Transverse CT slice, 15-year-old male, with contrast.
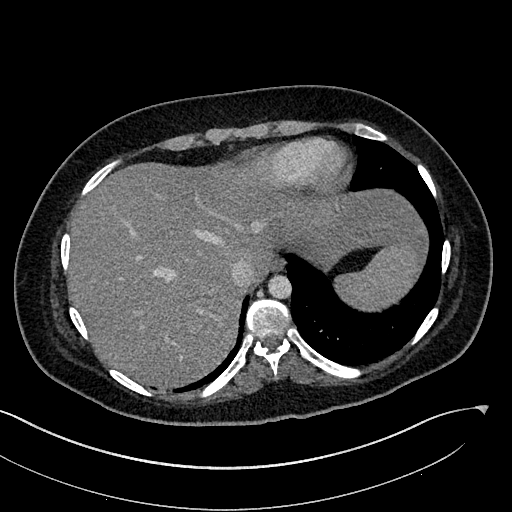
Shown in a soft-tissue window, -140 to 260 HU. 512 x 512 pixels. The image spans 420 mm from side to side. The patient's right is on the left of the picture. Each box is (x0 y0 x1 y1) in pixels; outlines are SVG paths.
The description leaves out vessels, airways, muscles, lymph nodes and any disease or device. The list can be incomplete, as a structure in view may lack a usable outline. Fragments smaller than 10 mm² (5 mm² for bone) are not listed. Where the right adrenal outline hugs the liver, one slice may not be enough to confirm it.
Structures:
Liver: outline M224 160L242 164L277 190L309 198H330L371 189L397 192L412 206L427 232V250L421 272L415 250L406 243L353 249L326 270L294 249H279L268 263V272L257 282L251 262L239 258L230 269V278L240 292L237 334L230 350L213 369L187 385L172 389L144 385L110 366L98 355L72 299L69 261L73 214L80 202L104 179L128 166L153 161L191 167Z. Right lung at outline M246 299L247 305L244 314L240 339L238 342L237 350L229 364L213 380L192 389H185L184 388L190 384L197 382L213 371L237 344L240 333V316L242 313L244 301Z. Heart: outline M318 135L341 140L353 156L351 179L347 187L336 195L313 197L280 189L270 185L247 166L266 148Z. Vertebral canal at outline M270 334L276 335L279 338V343L274 348H268L263 343V339Z. Esophagus: outline M277 258L282 259L283 267L279 271L272 272L270 271V264L273 260Z. Left lung: outline M354 136L385 144L415 167L433 197L443 242L437 298L415 332L392 353L366 363L349 365L324 356L300 334L292 316L293 288L288 276L287 256H296L320 272L337 299L348 308L362 314H381L399 306L414 289L430 252L428 226L405 195L393 187L352 188L360 155Z. The spleen is at outline M391 245L408 246L415 255L417 278L410 289L381 311H364L345 303L332 287L334 277L341 273L363 270L382 249Z. Bone at outline M66 235L69 237V252L67 265L65 267L62 264L61 246L62 239Z; outline M72 308L77 311L83 322L87 333L85 337L78 330L70 316V309Z; outline M110 164H112V166L101 180L94 187L84 192V188L90 179L97 172Z; outline M112 370L119 372L133 381L142 387L148 394L145 395L139 393L125 386L111 375L110 372Z; outline M248 335H250L252 339L250 345L245 352V360L243 364L224 385L214 392L208 395H204L205 389L231 364Z; outline M259 300H274L279 302L285 307L287 314L285 315L274 307H266L264 311L260 309L254 315L253 328L251 329L248 326L247 322L248 311L250 307Z; outline M284 340H287L289 346L287 350L279 357L277 361V367L274 371L270 363L263 356L258 355L254 351V347L256 343H259L262 347L267 349L268 354H272L276 353L279 350Z; outline M290 329L294 330L298 336L319 355L341 366L354 369L358 372V374L354 377H341L334 375L314 364L301 353L298 346L289 338L288 331Z; outline M357 124H362L382 134L384 138L377 139L358 134L355 131V126Z; outline M434 309L437 311L435 319L422 336L416 341H414L418 329L430 312Z; outline M420 166L423 167L428 173L433 183L435 192H433L430 189L422 177L418 169Z; outline M446 242L449 245V260L444 270L442 268V251L444 244Z. The body surface (skin) is at outline M299 84L348 88L388 102L419 123L442 146L465 177L485 216L493 252L487 305L469 346L446 366L381 397L311 417L255 425L190 426L143 421L115 413L49 377L32 358L20 331L14 303V268L28 220L44 188L63 161L94 132L141 108L195 96Z.